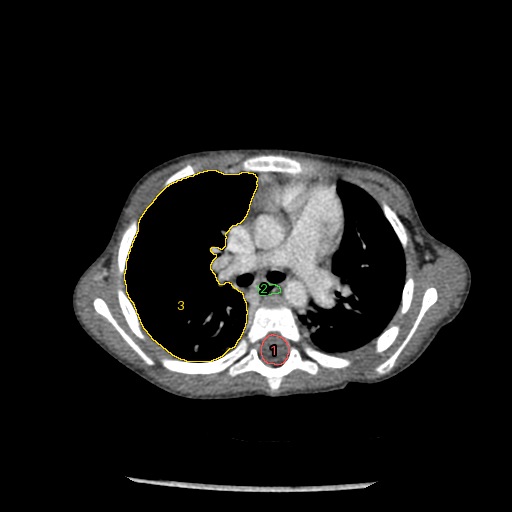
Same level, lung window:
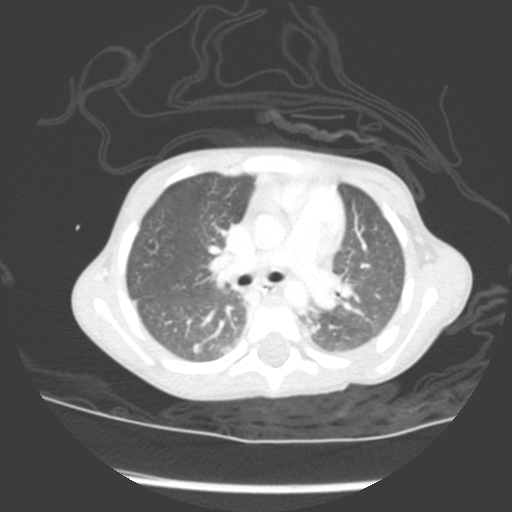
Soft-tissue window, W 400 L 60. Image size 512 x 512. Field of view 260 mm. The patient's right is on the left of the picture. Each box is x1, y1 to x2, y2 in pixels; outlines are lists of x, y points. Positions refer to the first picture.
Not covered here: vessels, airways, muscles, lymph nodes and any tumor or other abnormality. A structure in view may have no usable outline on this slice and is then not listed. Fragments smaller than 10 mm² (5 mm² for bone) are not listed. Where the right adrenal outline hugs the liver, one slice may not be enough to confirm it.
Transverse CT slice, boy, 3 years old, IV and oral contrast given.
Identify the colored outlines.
1: spinal canal
2: esophagus
3: right lung
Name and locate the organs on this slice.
[{"structure": "spinal canal", "location": ["x1=261 y1=334 x2=288 y2=364"]},
{"structure": "right lung", "location": ["outline [207, 170, 224, 174, 248, 172, 257, 177, 246, 216, 225, 234, 222, 249, 210, 249, 216, 254, 210, 265, 216, 279, 220, 284, 229, 282, 242, 292, 247, 314, 245, 327, 234, 347, 211, 361, 186, 361, 168, 352, 143, 328, 126, 292, 124, 273, 139, 219, 146, 208, 169, 184]"]},
{"structure": "left lung", "location": ["outline [340, 180, 364, 190, 381, 209, 403, 250, 405, 279, 397, 309, 378, 335, 354, 349, 325, 351, 310, 336, 319, 326, 308, 325, 300, 318, 309, 312, 316, 313, 317, 307, 329, 310, 339, 297, 347, 298, 353, 293, 332, 272, 332, 257, 340, 247, 344, 233, 344, 208, 336, 190]"]},
{"structure": "heart", "location": ["outline [275, 179, 320, 180, 337, 192, 343, 213, 343, 230, 327, 267, 290, 269, 253, 265, 231, 253, 228, 247, 231, 230, 243, 219, 255, 191, 265, 182]"]},
{"structure": "esophagus", "location": ["x1=257 y1=282 x2=280 y2=295"]},
{"structure": "bones", "location": ["outline [98, 298, 105, 303, 109, 313, 117, 325, 152, 362, 150, 364, 126, 341, 114, 325, 105, 316, 96, 311, 94, 301]", "outline [133, 225, 135, 226, 136, 231, 132, 237, 127, 251, 123, 269, 120, 270, 118, 265, 118, 252, 120, 244, 124, 234]", "outline [120, 292, 126, 297, 135, 312, 137, 326, 142, 337, 137, 336, 132, 331, 125, 318, 119, 302]", "outline [242, 341, 245, 342, 244, 352, 225, 368, 217, 372, 189, 374, 171, 370, 165, 365, 165, 363, 169, 360, 182, 361, 188, 363, 213, 362, 235, 350]", "x1=167 y1=166 x2=193 y2=183", "outline [253, 349, 256, 351, 258, 359, 263, 364, 271, 368, 279, 368, 282, 366, 288, 359, 290, 352, 294, 349, 297, 351, 302, 361, 313, 363, 316, 365, 317, 370, 315, 373, 310, 373, 298, 367, 294, 368, 280, 377, 281, 380, 279, 382, 279, 385, 274, 389, 270, 385, 268, 377, 262, 375, 255, 370, 248, 370, 231, 374, 230, 369, 248, 356]", "x1=244 y1=156 x2=301 y2=173", "x1=248 y1=308 x2=299 y2=341", "x1=306 y1=348 x2=346 y2=368", "outline [429, 288, 435, 289, 437, 294, 436, 300, 424, 312, 413, 333, 400, 350, 389, 370, 385, 373, 378, 373, 378, 368, 399, 349, 408, 337, 420, 313, 424, 294]", "x1=378 y1=327 x2=397 y2=351", "outline [385, 206, 393, 212, 401, 224, 407, 240, 405, 243, 402, 242, 391, 222, 386, 216, 384, 210]", "x1=402 y1=280 x2=413 y2=312"]},
{"structure": "skin surface", "location": ["outline [226, 149, 288, 149, 324, 154, 372, 164, 394, 175, 408, 191, 426, 228, 453, 249, 467, 266, 469, 288, 458, 313, 400, 372, 380, 381, 348, 385, 327, 392, 196, 399, 166, 391, 123, 365, 97, 344, 79, 322, 74, 309, 76, 285, 107, 244, 131, 190, 146, 173, 180, 156]"]}]